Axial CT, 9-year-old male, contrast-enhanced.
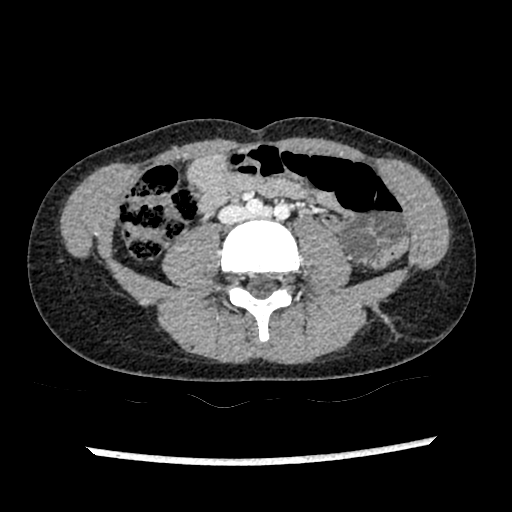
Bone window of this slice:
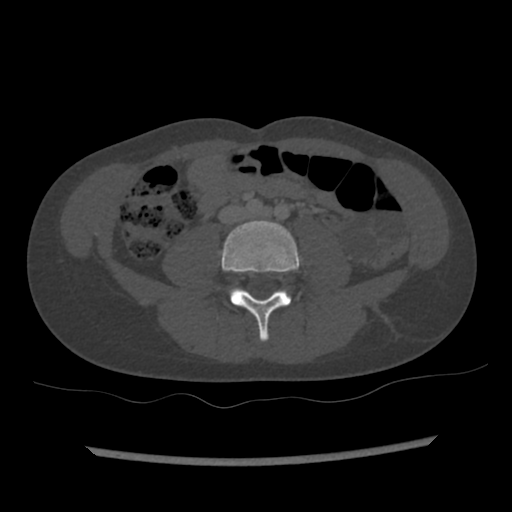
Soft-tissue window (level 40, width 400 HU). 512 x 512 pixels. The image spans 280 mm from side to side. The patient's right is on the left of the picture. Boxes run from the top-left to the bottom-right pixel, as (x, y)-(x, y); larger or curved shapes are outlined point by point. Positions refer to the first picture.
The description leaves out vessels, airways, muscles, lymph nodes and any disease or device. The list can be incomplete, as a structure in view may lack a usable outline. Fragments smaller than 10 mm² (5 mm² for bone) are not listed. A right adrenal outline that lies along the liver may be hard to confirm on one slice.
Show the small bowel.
Outline (259, 142) (302, 153) (367, 162) (377, 170) (381, 182) (400, 202) (408, 232) (367, 265) (358, 265) (348, 259) (338, 236) (320, 219) (320, 214) (334, 210) (312, 200) (262, 197) (255, 191) (245, 191) (213, 214) (200, 215) (199, 204) (185, 173) (190, 161) (204, 154); area 40.2 cm².
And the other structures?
- Large bowel: outline (161, 162) (174, 164) (179, 169) (181, 180) (193, 194) (198, 212) (193, 222) (156, 260) (141, 262) (132, 257) (121, 237) (116, 220) (117, 211) (124, 193) (138, 174) (146, 167); outline (406, 236) (409, 241) (406, 252) (393, 263) (378, 270) (372, 270) (372, 263) (399, 240); area 18.7 cm²
- Bone: outline (255, 220) (275, 222) (289, 232) (300, 258) (296, 269) (288, 271) (227, 271) (222, 268) (220, 253) (230, 232); outline (234, 288) (245, 290) (259, 300) (269, 297) (278, 290) (284, 290) (289, 295) (291, 299) (290, 302) (287, 305) (276, 308) (270, 314) (267, 322) (268, 337) (265, 340) (263, 341) (260, 339) (256, 318) (247, 309) (235, 305) (230, 300) (230, 291)
- Body surface (skin): outline (298, 117) (335, 120) (408, 148) (431, 164) (459, 198) (473, 236) (475, 277) (461, 317) (437, 344) (400, 365) (350, 377) (305, 381) (187, 381) (134, 375) (102, 367) (72, 351) (51, 331) (40, 315) (30, 289) (28, 245) (32, 225) (44, 197) (70, 167) (99, 150) (177, 122) (209, 118) (260, 127)